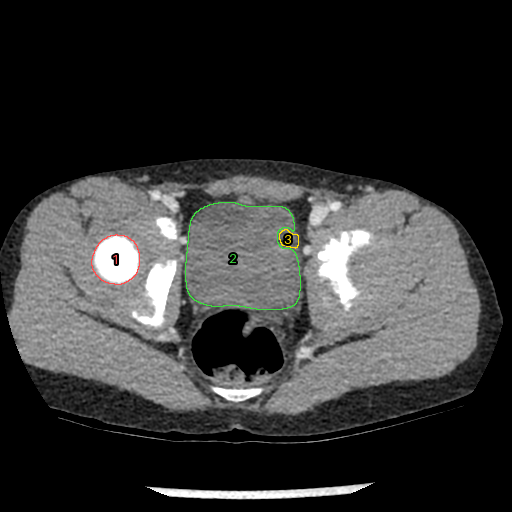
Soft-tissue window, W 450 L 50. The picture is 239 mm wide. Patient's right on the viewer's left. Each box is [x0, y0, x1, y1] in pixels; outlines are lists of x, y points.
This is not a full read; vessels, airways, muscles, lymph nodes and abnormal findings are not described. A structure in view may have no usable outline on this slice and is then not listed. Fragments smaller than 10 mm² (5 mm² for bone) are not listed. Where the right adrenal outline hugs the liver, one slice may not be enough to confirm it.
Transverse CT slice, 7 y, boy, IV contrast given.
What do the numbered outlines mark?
1: right femoral head
2: urinary bladder
3: large intestine
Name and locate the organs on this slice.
- Large intestine: [279, 229, 298, 248]
- Urinary bladder: outline 218,202 282,206 289,210 294,230 283,227 277,233 277,241 283,248 292,249 297,257 300,290 294,305 282,309 211,306 189,295 185,262 190,220 200,208
- Rectum: outline 230,307 252,312 276,330 285,355 285,366 278,375 254,385 224,387 210,382 196,369 189,351 195,327 208,313
- Right femoral head: [91, 234, 139, 284]
- Other bones: outline 169,261 173,261 175,263 175,272 167,294 163,312 163,320 159,325 150,325 143,323 134,316 134,313 140,316 151,316 154,313 154,307 151,299 146,292 146,281 148,275 156,264 165,264; [157, 218, 175, 239]; [216, 388, 259, 400]; outline 354,230 367,232 369,240 367,243 353,251 347,259 347,277 357,293 350,301 349,306 346,307 340,300 331,281 320,275 319,269 321,262 318,254 330,240 337,239 344,232 351,232
- Skin surface: outline 211,158 287,161 383,180 401,186 451,214 475,244 493,284 500,311 495,343 471,389 453,401 401,417 299,437 243,432 186,435 145,431 73,415 52,405 26,367 1,302 1,237 31,200 63,182 113,170